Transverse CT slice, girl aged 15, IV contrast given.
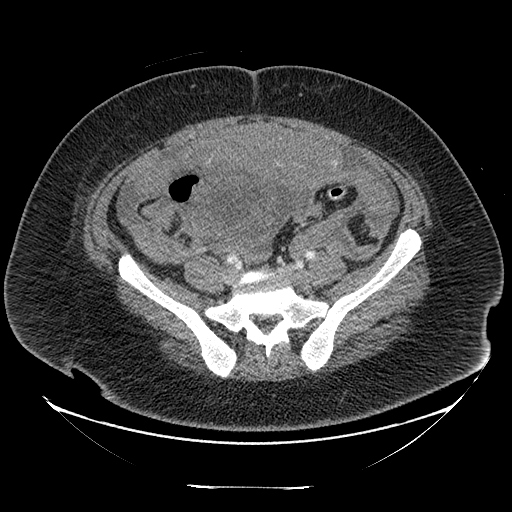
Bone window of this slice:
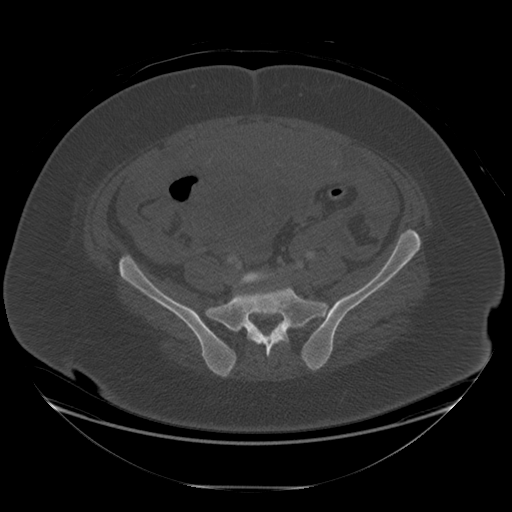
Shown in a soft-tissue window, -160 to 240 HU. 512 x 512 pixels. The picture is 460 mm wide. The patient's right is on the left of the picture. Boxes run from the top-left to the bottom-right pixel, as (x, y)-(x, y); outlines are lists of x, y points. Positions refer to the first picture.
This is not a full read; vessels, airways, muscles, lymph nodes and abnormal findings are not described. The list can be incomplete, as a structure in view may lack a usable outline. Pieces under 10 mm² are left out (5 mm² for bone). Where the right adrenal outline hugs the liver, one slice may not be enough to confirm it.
Structures:
Small bowel: outline (187, 173) (196, 173) (201, 177) (201, 180) (193, 189) (185, 203) (177, 203) (168, 196) (166, 187) (173, 178)
Bladder: outline (226, 170) (253, 170) (269, 174) (280, 178) (292, 191) (293, 201) (289, 212) (271, 241) (262, 248) (247, 251) (230, 244) (213, 233) (199, 216) (197, 196) (201, 187) (214, 175)
Large bowel: outline (333, 185) (343, 185) (346, 187) (346, 192) (344, 196) (337, 201) (331, 200) (327, 194) (328, 189)
Bone: outline (126, 255) (165, 295) (195, 311) (205, 325) (233, 351) (236, 358) (227, 375) (223, 376) (215, 373) (207, 365) (202, 355) (198, 338) (182, 319) (121, 276) (119, 262); outline (408, 229) (419, 236) (419, 249) (384, 285) (345, 314) (334, 333) (332, 351) (326, 362) (316, 369) (306, 364) (302, 351) (325, 319) (322, 316) (313, 317) (303, 326) (290, 327) (286, 331) (288, 341) (275, 343) (267, 355) (266, 346) (249, 339) (243, 326) (234, 331) (205, 313) (211, 307) (226, 304) (236, 294) (287, 287) (304, 300) (323, 302) (329, 309) (380, 271) (400, 235) with a hole (253, 312) (280, 313) (283, 319) (265, 335) (248, 318); outline (249, 272) (259, 272) (267, 276) (257, 281) (241, 283) (240, 282) (243, 275)
Body surface (skin): outline (218, 65) (251, 70) (296, 65) (338, 72) (396, 97) (442, 139) (476, 191) (494, 228) (503, 260) (502, 294) (487, 323) (490, 353) (474, 376) (398, 409) (339, 428) (294, 435) (221, 435) (181, 429) (125, 411) (109, 402) (85, 375) (65, 375) (21, 345) (9, 322) (2, 296) (2, 281) (24, 207) (55, 148) (81, 118) (120, 91) (162, 74)